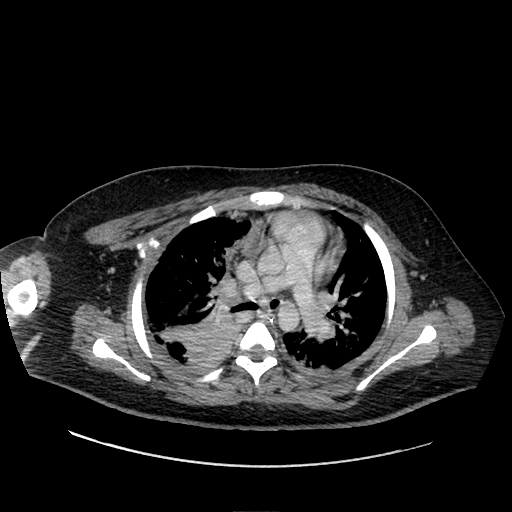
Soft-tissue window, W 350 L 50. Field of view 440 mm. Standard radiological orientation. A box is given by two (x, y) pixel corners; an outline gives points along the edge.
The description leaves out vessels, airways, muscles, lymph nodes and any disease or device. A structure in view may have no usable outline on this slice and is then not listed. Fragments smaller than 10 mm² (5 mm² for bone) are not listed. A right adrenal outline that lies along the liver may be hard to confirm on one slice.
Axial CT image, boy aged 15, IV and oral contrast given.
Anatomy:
| Structure | Location |
|---|---|
| Spinal canal | (249, 344)-(265, 360) |
| Right lung | outline (210, 218) (227, 218) (243, 223) (245, 231) (224, 247) (218, 257) (213, 257) (213, 265) (221, 267) (223, 272) (218, 278) (209, 271) (206, 273) (209, 283) (207, 290) (194, 296) (204, 301) (194, 311) (197, 317) (188, 322) (166, 321) (156, 326) (150, 320) (146, 305) (148, 279) (176, 236) (189, 226); (168, 343)-(183, 358); 45.4 cm² |
| Left lung | outline (334, 212) (355, 222) (371, 242) (383, 271) (385, 309) (379, 330) (363, 351) (338, 367) (324, 364) (315, 367) (305, 356) (298, 357) (289, 351) (284, 335) (302, 333) (307, 340) (321, 344) (334, 338) (338, 330) (348, 331) (344, 326) (350, 317) (344, 310) (348, 298) (340, 297) (341, 277) (330, 290) (332, 279) (347, 250) (345, 234) (334, 220); 46.5 cm² |
| Heart | outline (290, 209) (306, 209) (320, 214) (343, 239) (344, 253) (332, 277) (317, 287) (317, 296) (325, 310) (321, 315) (300, 312) (292, 293) (286, 288) (251, 300) (242, 292) (240, 280) (234, 272) (242, 260) (243, 242) (250, 227) (273, 212); 59.3 cm² |
| Esophagus | (262, 313)-(276, 326); 1.2 cm² |
| Bones | (7, 279)-(37, 315); outline (100, 338) (116, 355) (125, 360) (135, 370) (148, 376) (149, 379) (142, 379) (130, 370) (125, 364) (112, 357) (98, 357) (95, 355) (93, 352) (93, 345); outline (139, 283) (141, 284) (140, 297) (142, 323) (147, 346) (151, 356) (149, 356) (138, 343) (133, 331) (131, 319) (132, 300) (136, 287); outline (210, 206) (215, 212) (214, 215) (197, 221) (190, 221) (196, 214); (203, 369)-(221, 380); outline (239, 356) (246, 356) (254, 363) (260, 363) (269, 356) (275, 358) (276, 363) (261, 374) (256, 384) (252, 375) (247, 370) (236, 363) (235, 361); (240, 322)-(274, 349); (250, 192)-(283, 205); outline (427, 325) (430, 325) (436, 332) (436, 336) (431, 341) (427, 343) (416, 344) (411, 347) (401, 357) (394, 360) (376, 373) (363, 388) (357, 388) (363, 380) (371, 375) (392, 356) (396, 355) (412, 344) (419, 337) (423, 329); outline (366, 225) (369, 226) (380, 237) (391, 259) (394, 272) (395, 298) (393, 304) (393, 311) (390, 318) (389, 294) (386, 284) (384, 268) (378, 252) (366, 232) |
| Skin surface | outline (304, 164) (345, 164) (381, 172) (413, 189) (430, 206) (501, 307) (497, 339) (474, 386) (374, 425) (346, 429) (243, 431) (130, 415) (38, 379) (26, 368) (1, 293) (1, 246) (35, 236) (77, 197) (133, 172) (181, 165) (274, 168) |